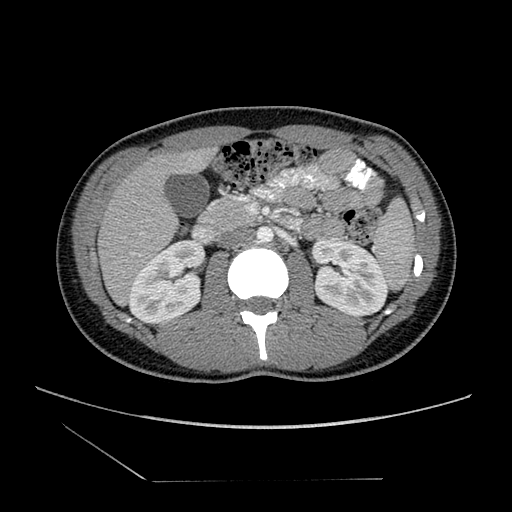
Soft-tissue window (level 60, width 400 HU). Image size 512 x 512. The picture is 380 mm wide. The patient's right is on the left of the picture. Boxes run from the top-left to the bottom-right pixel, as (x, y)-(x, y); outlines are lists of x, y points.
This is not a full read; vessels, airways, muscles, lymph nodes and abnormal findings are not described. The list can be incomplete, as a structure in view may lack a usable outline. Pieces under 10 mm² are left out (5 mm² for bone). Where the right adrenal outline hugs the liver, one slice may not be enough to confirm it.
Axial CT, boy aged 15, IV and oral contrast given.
Outlined structures:
- Spinal canal: (248, 296)-(271, 314)
- Liver: outline (209, 146) (216, 148) (202, 169) (172, 173) (165, 179) (163, 193) (176, 219) (173, 234) (137, 271) (127, 301) (120, 307) (104, 283) (97, 249) (98, 229) (110, 196) (120, 182) (146, 160) (166, 152)
- Gallbladder: (164, 174)-(209, 218)
- Spleen: outline (396, 197) (401, 197) (404, 200) (409, 211) (414, 233) (414, 246) (407, 280) (400, 290) (394, 291) (388, 287) (372, 247) (382, 218) (390, 202)
- Pancreas: (199, 196)-(256, 232)
- Duodenum: (191, 223)-(217, 243)
- Small intestine: outline (336, 148) (356, 152) (387, 180) (387, 196) (382, 202) (350, 207) (338, 214) (344, 229) (342, 237) (300, 237) (280, 223) (280, 207) (249, 192) (274, 174) (310, 164) (326, 151)
- Large intestine: (175, 220)-(188, 235); outline (252, 138) (281, 138) (317, 148) (319, 154) (314, 159) (282, 168) (257, 184) (237, 190) (226, 184) (212, 170) (210, 164) (217, 152) (226, 144); (342, 207)-(381, 245)
- Right kidney: outline (182, 240) (193, 240) (200, 244) (204, 251) (203, 262) (189, 268) (200, 282) (199, 301) (186, 312) (166, 321) (146, 323) (139, 320) (129, 308) (130, 291) (136, 275) (157, 254)
- Left kidney: outline (325, 239) (350, 242) (367, 250) (373, 256) (387, 288) (384, 303) (379, 310) (363, 316) (349, 315) (325, 303) (316, 295) (315, 279) (322, 265) (314, 257) (312, 246) (316, 241)
- Bones: outline (252, 248) (265, 248) (273, 251) (285, 265) (287, 270) (287, 286) (278, 297) (255, 295) (242, 299) (230, 288) (228, 284) (228, 271) (232, 262) (240, 253); outline (245, 311) (252, 312) (257, 315) (263, 315) (269, 312) (274, 312) (277, 316) (275, 321) (270, 323) (265, 329) (265, 358) (262, 358) (260, 356) (260, 349) (253, 328) (242, 319) (242, 313); (414, 256)-(422, 274)
- Skin surface: outline (236, 106) (303, 106) (374, 122) (403, 137) (430, 170) (453, 223) (455, 271) (439, 316) (424, 336) (396, 360) (373, 371) (333, 381) (296, 381) (270, 374) (230, 383) (186, 383) (147, 375) (110, 359) (75, 324) (58, 282) (56, 242) (68, 199) (85, 170) (106, 148) (129, 134) (187, 114)